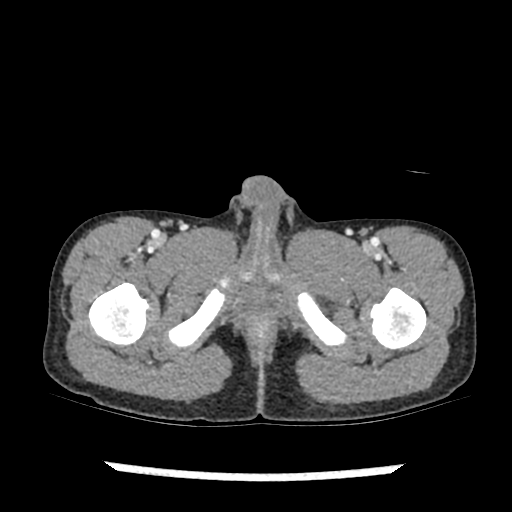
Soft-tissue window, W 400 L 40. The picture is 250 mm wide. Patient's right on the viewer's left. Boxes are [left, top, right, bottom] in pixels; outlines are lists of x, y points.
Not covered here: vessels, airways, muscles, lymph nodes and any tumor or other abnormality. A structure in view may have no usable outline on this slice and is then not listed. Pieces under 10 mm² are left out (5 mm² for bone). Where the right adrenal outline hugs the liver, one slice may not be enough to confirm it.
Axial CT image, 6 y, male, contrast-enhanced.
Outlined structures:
Right proximal femur: outline 125,283 129,283 135,288 139,296 147,302 147,306 144,312 145,324 141,334 135,340 122,344 112,342 99,335 94,329 89,316 90,308 97,298. Rectum at [248, 318, 270, 348]. The left proximal femur is at [371, 288, 425, 347]. Other bones: outline 214,289 223,294 224,299 213,319 192,343 185,346 178,346 175,344 169,338 170,330 190,318 199,309 204,300; outline 304,292 312,299 322,314 343,332 345,335 343,342 331,345 326,344 314,332 305,319 298,305 298,296. The outer skin contour is at outline 255,177 273,180 307,213 319,219 414,220 435,226 458,244 473,281 476,332 473,366 456,390 415,409 369,419 322,423 257,419 216,425 173,423 120,413 68,391 52,378 44,362 50,280 58,254 76,228 96,216 124,210 161,210 198,216 213,214 222,209 245,182.